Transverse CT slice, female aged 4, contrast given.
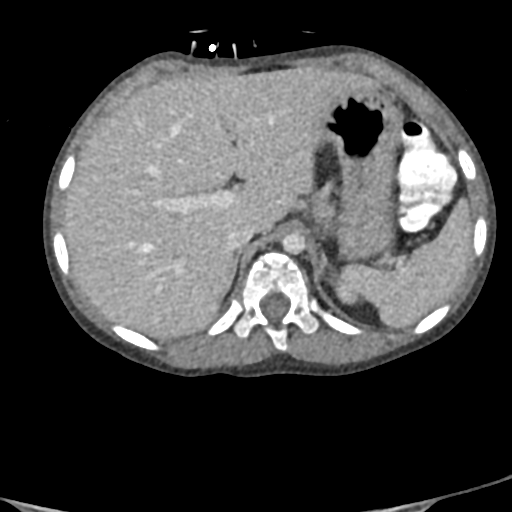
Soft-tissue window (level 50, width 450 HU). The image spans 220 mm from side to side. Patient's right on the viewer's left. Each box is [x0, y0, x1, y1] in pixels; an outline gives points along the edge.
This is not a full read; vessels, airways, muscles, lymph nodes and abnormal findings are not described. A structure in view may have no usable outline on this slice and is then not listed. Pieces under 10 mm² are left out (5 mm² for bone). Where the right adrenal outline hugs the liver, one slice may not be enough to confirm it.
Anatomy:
| Structure | Location |
|---|---|
| Liver | outline 302,68 354,74 375,80 378,85 369,91 347,93 330,105 315,143 310,191 300,194 292,210 276,225 256,232 233,251 227,282 219,294 212,322 198,333 165,341 121,325 91,306 80,294 72,276 64,216 76,158 95,127 127,99 158,82 |
| Right adrenal gland | outline 239,248 242,248 242,250 236,262 233,280 225,296 221,299 221,295 228,285 236,252 |
| Spinal canal | [260, 293, 289, 323] |
| Pancreas | [311, 193, 336, 237] |
| Stomach | outline 367,92 379,92 389,97 400,113 399,151 391,194 395,236 381,256 368,261 353,261 345,259 337,247 342,201 340,157 332,148 319,145 318,140 324,119 335,102 350,94 |
| Left adrenal gland | [319, 248, 336, 284] |
| Left kidney | [335, 277, 358, 305] |
| Spleen | outline 463,198 470,216 471,247 461,281 444,301 422,318 402,327 388,327 382,321 378,308 344,277 342,269 349,264 383,271 402,266 417,250 438,237 456,204 |
| Large intestine | outline 407,118 421,122 428,128 437,147 450,159 458,175 455,191 447,205 426,228 414,232 405,231 397,225 393,199 401,155 402,126 |
| Skeleton | [54, 233, 68, 272]; [59, 156, 74, 188]; [114, 326, 156, 349]; [209, 300, 241, 335]; outline 268,253 287,256 300,272 306,290 307,306 309,307 313,300 317,307 316,311 311,308 308,311 317,324 313,331 306,332 293,321 285,324 282,321 290,309 290,298 280,289 270,289 258,303 267,323 264,325 253,324 245,336 237,333 236,326 239,322 243,319 247,321 248,316 253,318 256,314 252,307 246,311 243,293 253,265; [267, 329, 286, 349]; [321, 313, 359, 334]; [415, 306, 448, 332]; [458, 150, 475, 178]; [474, 219, 486, 254] |
| Outer skin contour | outline 326,44 373,50 408,68 455,115 481,157 495,204 495,243 485,280 461,320 420,349 375,367 343,375 176,375 133,361 89,335 76,322 58,294 46,260 42,235 44,198 52,167 68,133 88,105 119,74 154,54 187,52 204,59 214,56 246,58 |